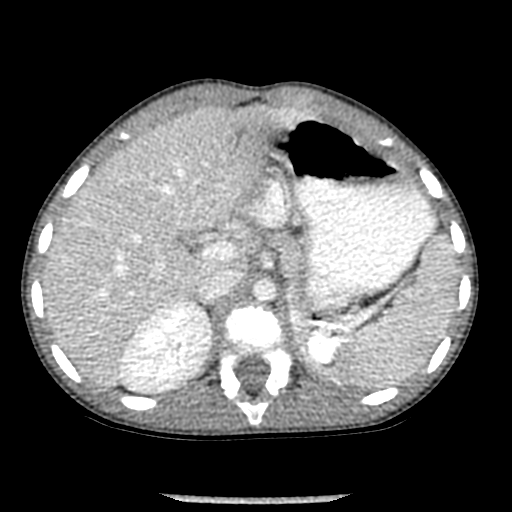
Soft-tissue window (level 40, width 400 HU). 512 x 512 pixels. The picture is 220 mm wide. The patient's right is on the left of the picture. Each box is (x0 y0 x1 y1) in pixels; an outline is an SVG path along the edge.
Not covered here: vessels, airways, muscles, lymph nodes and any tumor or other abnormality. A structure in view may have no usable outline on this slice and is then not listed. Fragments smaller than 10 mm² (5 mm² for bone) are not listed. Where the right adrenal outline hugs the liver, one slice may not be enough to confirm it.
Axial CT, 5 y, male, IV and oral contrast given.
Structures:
[{"structure": "liver", "location": ["outline M253 103L299 112L270 135L259 171L238 207L241 218L259 235L254 250L238 267L200 282L192 299L166 301L148 313L123 344L117 383L110 388L93 384L60 346L44 303L46 259L66 206L98 165L162 122L201 106L235 108Z"]},
{"structure": "right kidney", "location": ["outline M179 300L199 305L210 320L211 346L204 366L189 381L164 393L151 395L132 391L122 384L119 377L122 356L131 335L149 313Z"]},
{"structure": "spinal canal", "location": ["outline M249 356H258L262 358L268 365V374L263 385L255 389L243 387L237 375L238 364L243 359Z"]},
{"structure": "stomach", "location": ["outline M304 116L332 122L391 159L420 188L439 219L413 263L401 276L387 287L358 300L334 305L308 303L302 284V224L258 226L250 223L243 212V205L266 160L272 137Z"]},
{"structure": "pancreas", "location": ["outline M270 231H285L290 234L299 245L301 296L311 310L303 319L296 323L290 317L278 255L273 249L267 248L264 244V237Z"]},
{"structure": "large intestine", "location": ["outline M347 303L355 304L359 308V314L336 353L326 365L322 366L308 346L304 336L303 326L311 317Z"]},
{"structure": "spleen", "location": ["outline M443 231L448 233L453 244L457 293L450 321L429 359L416 373L390 385L367 390L349 386L340 375L341 360L348 345L387 309L399 290L412 282L425 246Z"]},
{"structure": "bones", "location": ["(31 281 43 317)", "(38 223 52 252)", "(51 345 80 381)", "(63 165 88 196)", "(122 396 155 410)", "outline M230 355L233 356L231 358L233 362L230 367L231 370L240 383L236 395L231 398L224 393L225 390L221 386L220 373L223 367L222 360Z", "outline M248 306L254 308L260 306L264 311H270L272 313L277 320V324L280 329L278 337L279 340L276 338L272 343L264 347L248 343L242 338L236 339L235 342L232 338H228L230 335L226 323L228 317L234 309Z", "(238 402 267 424)", "outline M278 348L289 357L290 363L288 367V379L285 385L278 388L277 393L273 394L270 393L265 386L268 376L271 373V364L266 357H263L269 351L274 352Z", "(362 387 396 404)", "(420 168 442 197)", "(427 337 450 372)", "(450 222 465 252)", "(457 275 470 309)"]},
{"structure": "skin surface", "location": ["outline M206 78L247 84L306 82L353 98L402 131L434 164L457 199L471 233L477 261L478 294L473 321L463 347L444 377L420 401L396 417L368 427L339 431L233 436L158 433L121 425L92 413L71 398L42 364L23 314L21 275L28 239L44 200L72 161L120 115L162 89Z"]}]